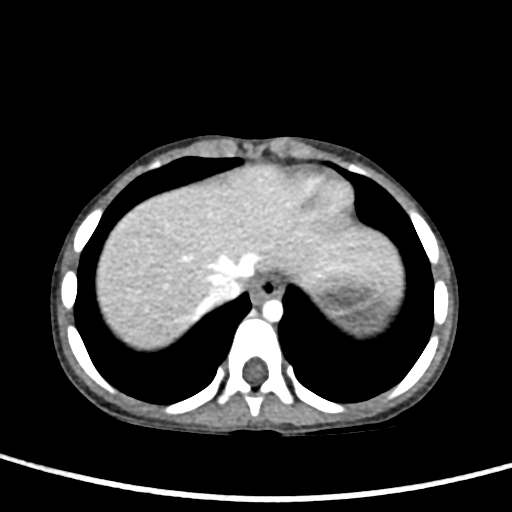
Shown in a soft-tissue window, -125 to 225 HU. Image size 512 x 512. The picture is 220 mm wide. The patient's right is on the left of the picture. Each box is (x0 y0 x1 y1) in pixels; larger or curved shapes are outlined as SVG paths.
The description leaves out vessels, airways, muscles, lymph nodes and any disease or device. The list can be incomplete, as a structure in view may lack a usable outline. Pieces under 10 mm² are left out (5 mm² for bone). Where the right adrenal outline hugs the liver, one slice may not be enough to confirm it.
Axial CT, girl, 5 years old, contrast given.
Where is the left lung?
Outline M340 170L374 182L397 203L419 239L433 283V319L427 342L419 356L396 383L358 401H333L301 383L294 366L284 354L278 330L284 316V297L289 288L303 296L333 334L353 345L378 343L396 327L406 310L410 281L402 251L387 233L360 218L356 208V188Z.
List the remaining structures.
- Right lung: outline M181 158H227L239 162L152 193L133 204L115 221L101 242L93 268V301L99 321L107 335L126 352L155 356L171 350L209 314L242 295L247 297L250 307L237 322L229 348L211 380L184 399L155 403L129 395L98 370L76 324L74 306L82 253L109 206L137 178Z
- Liver: outline M267 162L279 167L295 202L316 221L335 229L359 225L377 232L394 246L404 276L400 306L396 308L391 295L372 283L339 282L306 291L281 273L263 271L257 273L237 296L201 313L169 344L144 351L121 342L106 323L96 294L98 263L115 226L132 209L150 198Z
- Spinal canal: (242 357 268 385)
- Esophagus: (250 273 285 305)
- Heart: outline M293 164L327 166L347 180L353 190V209L357 222L353 225L338 227L324 223L308 213L294 197L285 176L286 168Z
- Stomach: outline M335 284H364L384 292L392 304V312L387 324L378 332L359 338L354 337L339 326L314 299V295L318 291Z
- Bones: (61 272 76 307); outline M71 326L78 333L95 370L112 389V391L100 385L80 365L72 351L68 339V328Z; (74 210 100 251); outline M219 368H221L223 374L217 385L216 391L211 398L197 407L184 412L170 413L166 410L170 406L190 398L206 388L215 378Z; outline M247 319L262 320L269 324L273 330L281 357L280 373L291 398L289 403L284 402L271 390L267 392L261 390L262 385L269 377V371L266 362L257 355L247 359L242 366L241 377L249 386V390L246 392L236 390L222 403L219 401L226 391L230 377L229 355L234 338L240 325Z; (246 397 262 415); outline M290 366L294 378L303 387L317 396L340 406L342 410L337 412H325L302 400L296 393L294 382L287 371L288 367Z; outline M433 337L437 338V345L429 365L421 376L409 388L391 397L390 396L392 393L411 370Z; outline M412 212L417 214L426 223L436 240L438 248V257L435 262H433L428 256L416 231L411 217Z; (434 281 448 323)
- Skin surface: outline M203 136H289L341 146L375 165L428 217L451 260L458 310L447 361L431 388L413 405L384 421L310 435L287 436L259 431L207 434L149 427L114 418L91 403L72 383L58 358L51 324L53 273L72 225L98 195L142 158L162 147Z